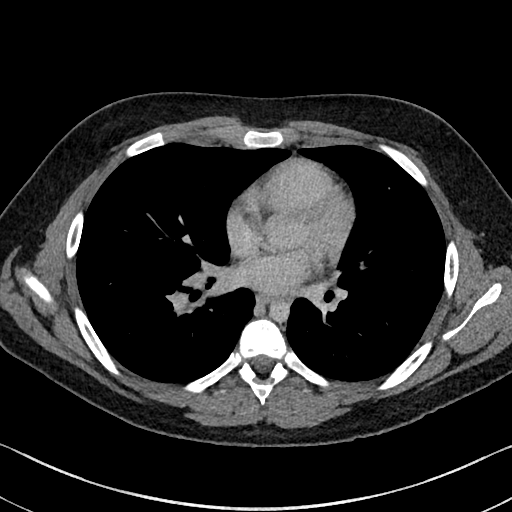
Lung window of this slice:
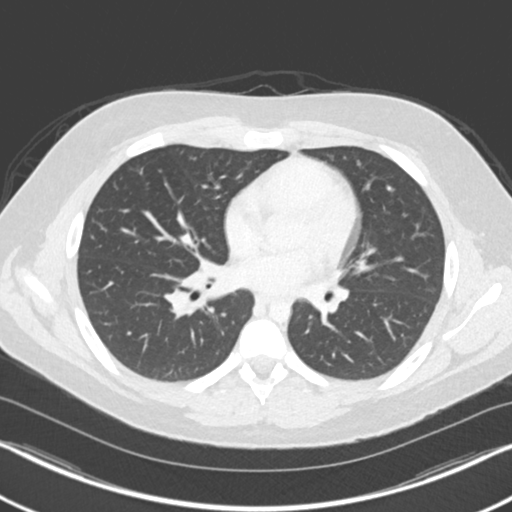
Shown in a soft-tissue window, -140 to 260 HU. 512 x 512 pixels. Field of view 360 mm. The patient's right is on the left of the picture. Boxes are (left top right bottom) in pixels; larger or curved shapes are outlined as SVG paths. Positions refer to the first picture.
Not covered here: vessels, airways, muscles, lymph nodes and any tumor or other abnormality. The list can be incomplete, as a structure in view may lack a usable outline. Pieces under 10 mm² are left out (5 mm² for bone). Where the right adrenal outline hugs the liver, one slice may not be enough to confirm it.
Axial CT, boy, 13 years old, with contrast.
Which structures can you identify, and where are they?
Right lung at outline M168 144L273 150V164L243 188L227 208L225 236L229 247L228 259L218 265L196 252L199 268L181 280L179 289L164 296L177 318L202 308L208 300L240 288L253 295L251 316L226 358L208 373L186 381L150 379L123 365L92 326L76 273L84 219L100 187L130 158Z with a hole M147 211L171 240L163 236L145 214Z with a hole M179 213L184 220V226L177 220Z with a hole M185 233L190 234L195 248L180 240Z; (191 290 198 299). Heart: outline M296 156L317 162L337 174L348 185L353 199L355 215L331 282L324 291L315 295H278L240 285L232 270L227 228L230 207L264 173Z. The spinal canal is at (251 355 273 374). Esophagus at (260 293 272 304). Left lung at outline M329 146H359L392 160L423 189L443 231V286L435 308L401 362L369 379H339L319 373L296 354L288 340V321L292 305L297 300H306L316 308L321 313V322L333 329L326 317L348 297V291L339 285V280L345 271L342 257L360 216L356 198L338 170L301 152L304 148Z with a hole M359 259H365L370 268L359 272L355 268Z. Bones: outline M30 277L35 278L46 289L50 298L48 301L41 297L26 282V278Z; (66 214 82 256); outline M77 309L81 311L86 317L89 324L104 347L117 373H114L109 370L91 350L79 328L76 319Z; outline M158 133L161 134V139L163 142L162 144L155 145L135 154H128L127 151L133 144L144 138Z; outline M232 353L234 355L237 353L240 356V360L229 371L200 391L196 392L187 389V386L192 382L208 375L219 368L230 357Z; outline M245 363L250 367L255 375L252 379L254 383L260 385H272L269 393L264 398L263 403L260 401V399L254 393L251 386L239 372Z; (240 320 285 358); (244 131 282 146); (271 363 286 383); outline M289 352L293 353L306 368L321 377L326 382V385H321L310 381L291 367L285 360V357Z; outline M427 343L430 344V347L420 364L404 380L391 387L382 389L381 386L391 375L411 355Z; outline M382 146L403 154L420 171L425 179V183H421L411 175L385 151L382 148Z; outline M498 283L501 286V289L496 299L491 303L483 305L478 308L460 329L450 337L445 339L443 337L444 334L460 326L469 316L476 302L494 284Z; (444 243 458 294). The skin surface is at outline M154 92H206L257 98L372 94L416 104L446 121L475 150L511 197V374L416 421L377 435L325 445L240 447L170 437L132 425L88 403L1 349V210L54 146L79 122L113 102Z.